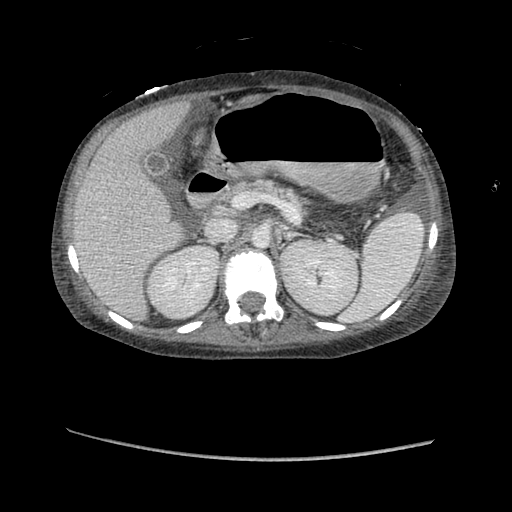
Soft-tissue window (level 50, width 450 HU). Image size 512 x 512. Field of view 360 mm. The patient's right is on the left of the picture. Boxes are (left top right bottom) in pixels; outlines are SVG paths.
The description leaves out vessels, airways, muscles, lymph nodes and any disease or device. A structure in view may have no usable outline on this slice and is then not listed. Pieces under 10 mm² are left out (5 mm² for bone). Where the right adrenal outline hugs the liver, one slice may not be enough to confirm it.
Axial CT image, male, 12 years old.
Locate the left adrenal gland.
Outline M282 224L287 225L294 231L306 234L308 236L293 237L289 240H285L280 228V225Z.
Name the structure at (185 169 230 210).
Duodenum.
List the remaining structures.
- Liver: outline M179 100H190L193 104L169 140L142 156L141 166L167 199L170 216L183 227L184 236L177 246L158 255L147 267L143 290L148 317L138 322L110 309L86 282L74 241L73 209L90 162L108 135L146 110Z; (236 94 263 104)
- Gallbladder: (143 151 169 175)
- Right kidney: outline M197 244L209 246L219 254V269L213 294L208 303L193 315L182 319L167 318L160 314L149 300L146 286L150 272L170 254Z
- Stomach: outline M281 91L319 94L361 107L374 116L383 136L385 164L379 182L369 196L356 202L341 203L273 172L232 178L202 162L210 143L212 126L221 113L254 104Z
- Pancreas: outline M248 180H272L279 182L292 189L301 197L307 205V211L305 216L303 217L294 205L285 198L266 191L248 189L240 191L229 198L226 197L227 191L232 186Z
- Spinal canal: (239 291 262 310)
- Left kidney: outline M300 239L338 244L354 257L358 272L357 288L351 301L339 312L328 316L313 313L297 302L285 287L280 270V253L289 243Z
- Spleen: outline M403 211L416 214L424 227L421 251L409 280L374 315L352 323L338 321L337 316L354 301L360 289L361 256L368 234L382 221Z
- Bones: (68 247 78 269); (109 312 131 327); (179 322 200 333); outline M250 251L259 252L270 260L276 281L275 301L281 308L282 315L279 319L272 317L259 319L258 316L265 311V296L258 291L248 290L238 298L236 303L240 313L246 315L249 319L247 321L229 323L226 321L229 303L225 282L228 264L233 256Z; (318 322 343 331); (381 301 399 319); (428 225 437 247)
- Skin surface: outline M258 70H300L353 84L390 103L420 131L445 182L455 239L453 282L440 309L424 326L404 337L330 358L172 357L143 351L81 324L58 291L50 255L60 186L81 141L110 112L152 88L217 74Z